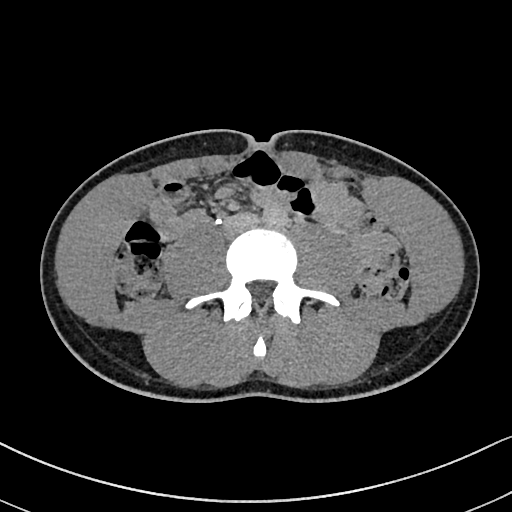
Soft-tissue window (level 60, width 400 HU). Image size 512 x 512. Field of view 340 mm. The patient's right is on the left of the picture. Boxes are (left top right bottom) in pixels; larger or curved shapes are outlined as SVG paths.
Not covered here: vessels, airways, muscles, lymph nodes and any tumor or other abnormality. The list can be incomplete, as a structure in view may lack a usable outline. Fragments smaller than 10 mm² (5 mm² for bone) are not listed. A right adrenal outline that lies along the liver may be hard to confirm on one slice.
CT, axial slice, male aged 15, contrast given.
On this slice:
Small bowel: outline M173 180L186 184L190 189L189 196L175 207L176 216L193 208L201 207L205 209L206 214L211 219L206 222L192 224L180 237L165 242L161 230L150 218L148 211L151 202L158 195L163 184Z; (215 187 235 199); outline M257 148L266 150L287 172L318 182L342 184L352 197L376 213L386 232L396 237L399 262L372 294L360 289L357 266L350 249L326 226L313 219L262 207L252 199L250 184L230 173L240 158Z
Large bowel: outline M140 219L155 226L162 237V283L155 296L149 300H138L120 293L112 276V268L124 235L130 225Z; outline M400 264L407 266L411 271L410 281L400 299H385L380 294V288L388 275Z
Bone: outline M252 229L272 230L282 234L296 253V268L292 274L294 284L300 288L330 294L339 304L336 306L305 295L299 302L300 320L294 323L274 308L272 294L278 283L271 279H253L244 285L251 296V310L239 320H224V302L220 297L187 308L186 304L192 298L223 292L230 286L232 275L226 265L227 251L237 237Z; (253 336 265 356)
Body surface (skin): outline M214 128L235 130L258 140L288 130L336 134L394 156L437 186L467 222L479 259V283L471 314L447 352L427 370L393 389L328 403H304L274 397H241L210 403L169 401L118 387L81 363L55 331L42 297L40 260L54 217L87 178L123 154L171 136Z